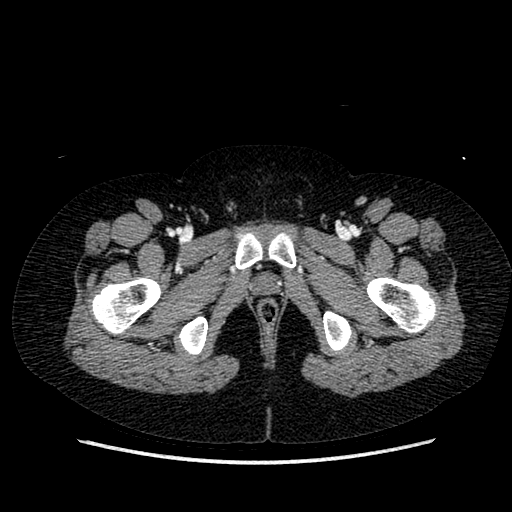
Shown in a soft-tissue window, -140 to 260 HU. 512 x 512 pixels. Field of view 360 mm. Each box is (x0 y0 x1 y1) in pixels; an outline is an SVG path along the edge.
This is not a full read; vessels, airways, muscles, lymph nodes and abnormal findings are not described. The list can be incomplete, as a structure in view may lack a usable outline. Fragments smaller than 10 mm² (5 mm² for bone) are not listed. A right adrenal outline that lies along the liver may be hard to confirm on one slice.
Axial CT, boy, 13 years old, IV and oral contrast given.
Anatomy:
[{"structure": "rectum", "location": ["outline M265 297L273 298L278 305L277 318L273 327L269 330H266L263 327L256 309L258 301Z"]},
{"structure": "prostate", "location": ["outline M263 271H271L282 279V287L279 292L264 295L256 294L250 289V283L252 278L257 273Z"]},
{"structure": "right proximal femur", "location": ["outline M141 278H149L157 283L160 290L158 299L119 333L108 331L94 315L93 299L95 295L109 284H122Z"]},
{"structure": "left proximal femur", "location": ["outline M379 277L389 278L405 284L417 285L429 293L435 302V308L431 320L423 329L416 333L407 331L372 300L368 295V285L372 280Z"]},
{"structure": "other bones", "location": ["outline M198 317L204 318L207 322V332L201 350L198 353H191L182 345L179 335L185 325Z", "outline M246 234L253 235L259 243L261 247V257L247 267L239 269L236 266V253L242 237Z", "outline M279 234H284L289 239L293 247L295 264L292 267H288L280 263L273 259L269 254L268 249L270 243Z", "outline M327 312L337 314L345 319L349 325L351 334L346 344L340 349H333L326 339L323 320L324 315Z"]},
{"structure": "skin surface", "location": ["outline M246 144L302 146L322 152L360 175L382 172L427 180L451 191L478 213L510 259V295L491 354L482 373L470 387L412 421L352 439L301 445H208L163 439L117 425L74 403L28 368L12 328L14 293L32 245L54 215L74 197L96 184L148 172L178 174L213 150Z"]}]